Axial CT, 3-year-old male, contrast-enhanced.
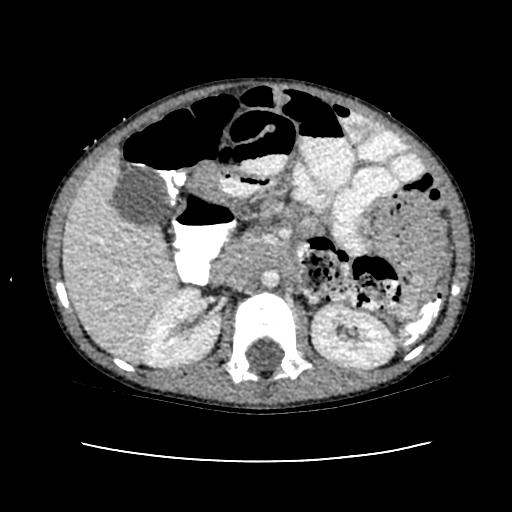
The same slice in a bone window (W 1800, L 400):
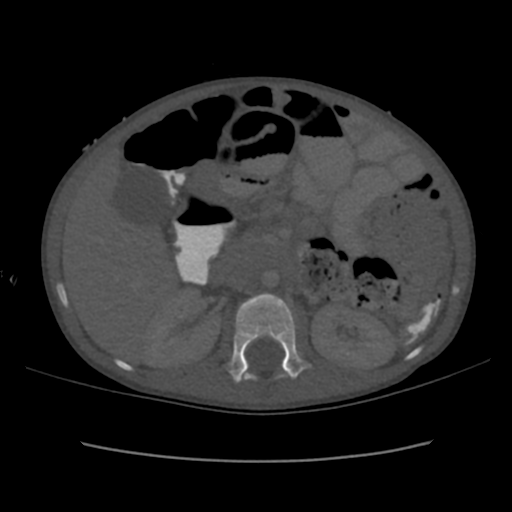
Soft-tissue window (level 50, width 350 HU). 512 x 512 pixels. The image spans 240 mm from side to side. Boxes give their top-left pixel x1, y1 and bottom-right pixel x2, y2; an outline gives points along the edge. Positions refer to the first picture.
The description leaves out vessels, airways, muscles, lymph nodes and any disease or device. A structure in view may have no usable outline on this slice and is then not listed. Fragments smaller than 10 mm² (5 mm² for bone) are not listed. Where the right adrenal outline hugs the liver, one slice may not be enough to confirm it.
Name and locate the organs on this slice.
[{"structure": "liver", "location": ["outline [115, 148, 119, 151, 120, 168, 109, 188, 111, 210, 120, 222, 130, 227, 142, 230, 160, 227, 177, 278, 177, 286, 159, 301, 141, 329, 137, 344, 139, 365, 112, 356, 90, 337, 70, 300, 62, 259, 64, 229, 74, 197, 93, 166]"]},
{"structure": "gallbladder", "location": ["outline [131, 167, 143, 167, 155, 171, 163, 178, 167, 186, 168, 208, 160, 221, 151, 227, 140, 227, 124, 221, 116, 213, 112, 204, 114, 182, 121, 172]"]},
{"structure": "large intestine", "location": ["outline [220, 90, 231, 92, 238, 98, 239, 110, 223, 133, 216, 160, 198, 162, 189, 171, 184, 186, 231, 207, 237, 227, 218, 252, 208, 283, 205, 286, 184, 285, 176, 270, 168, 238, 167, 216, 171, 198, 166, 179, 148, 166, 123, 166, 120, 144, 130, 133, 160, 114]", "outline [317, 234, 330, 236, 351, 254, 377, 253, 395, 265, 403, 285, 403, 298, 397, 311, 402, 322, 416, 314, 438, 280, 449, 274, 445, 303, 418, 344, 408, 351, 401, 351, 395, 334, 373, 312, 338, 301, 311, 305, 298, 293, 295, 280, 299, 244, 306, 236]"]},
{"structure": "right kidney", "location": ["outline [184, 287, 196, 288, 211, 300, 221, 313, 220, 327, 213, 347, 203, 358, 188, 365, 173, 368, 150, 367, 140, 356, 144, 329, 163, 301, 171, 293]"]},
{"structure": "small intestine", "location": ["outline [254, 84, 300, 88, 356, 110, 404, 140, 437, 180, 444, 201, 451, 270, 437, 278, 429, 293, 406, 319, 400, 315, 405, 298, 404, 279, 389, 255, 380, 251, 354, 252, 329, 233, 313, 232, 300, 236, 283, 224, 242, 222, 231, 204, 187, 186, 188, 177, 198, 164, 217, 161, 224, 134, 242, 108, 239, 93]"]},
{"structure": "duodenum", "location": ["outline [288, 248, 295, 250, 297, 253, 295, 274, 291, 281, 284, 279, 274, 268, 266, 268, 237, 270, 230, 273, 223, 284, 215, 285, 212, 282, 214, 265, 223, 252, 269, 254]"]},
{"structure": "pancreas", "location": ["x1=231 y1=236 x2=268 y2=251"]},
{"structure": "spinal canal", "location": ["x1=246 y1=337 x2=283 y2=371"]},
{"structure": "left kidney", "location": ["outline [331, 303, 364, 310, 378, 318, 395, 339, 395, 351, 391, 359, 372, 369, 357, 370, 336, 365, 322, 356, 314, 348, 310, 328, 317, 311]"]},
{"structure": "skeleton", "location": ["x1=56 y1=283 x2=68 y2=307", "x1=114 y1=359 x2=132 y2=370", "outline [262, 293, 273, 294, 287, 304, 295, 326, 296, 350, 299, 356, 311, 366, 303, 369, 294, 378, 288, 375, 277, 377, 285, 372, 281, 366, 285, 355, 284, 350, 276, 340, 263, 335, 250, 342, 244, 352, 248, 363, 246, 370, 256, 379, 242, 379, 236, 382, 228, 371, 236, 331, 236, 313, 243, 302]", "x1=405 y1=346 x2=422 y2=359", "x1=452 y1=285 x2=459 y2=294"]},
{"structure": "outer skin contour", "location": ["outline [226, 80, 288, 81, 332, 90, 372, 104, 417, 134, 438, 156, 457, 184, 469, 211, 474, 239, 469, 299, 459, 326, 446, 346, 401, 381, 366, 395, 303, 407, 236, 409, 206, 405, 145, 393, 115, 381, 88, 363, 63, 332, 47, 294, 42, 268, 45, 219, 60, 182, 90, 144, 140, 110, 178, 92]"]}]